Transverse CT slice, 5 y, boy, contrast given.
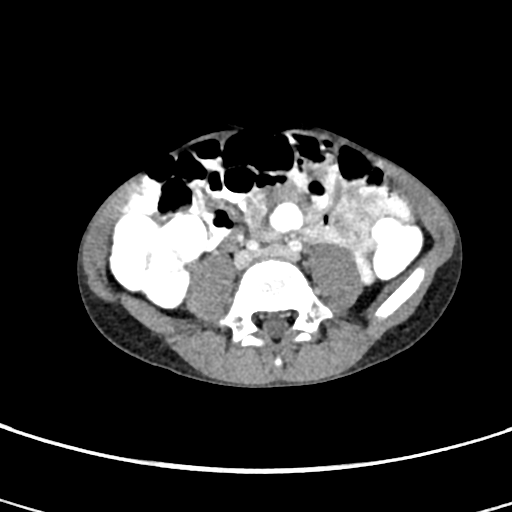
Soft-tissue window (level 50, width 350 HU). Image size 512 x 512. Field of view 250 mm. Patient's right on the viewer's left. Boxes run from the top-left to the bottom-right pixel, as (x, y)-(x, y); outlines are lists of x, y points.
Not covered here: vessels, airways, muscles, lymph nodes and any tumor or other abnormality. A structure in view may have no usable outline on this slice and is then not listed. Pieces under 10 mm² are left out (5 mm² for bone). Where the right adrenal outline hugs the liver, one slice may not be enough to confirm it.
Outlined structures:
| Label | Position |
|---|---|
| Small intestine | outline (252, 131) (301, 132) (328, 138) (339, 144) (335, 168) (343, 185) (381, 188) (391, 180) (403, 192) (413, 206) (416, 220) (410, 223) (385, 215) (374, 222) (370, 230) (374, 242) (370, 261) (371, 283) (366, 285) (362, 282) (356, 260) (349, 250) (330, 242) (310, 243) (298, 234) (306, 216) (323, 210) (330, 202) (329, 188) (315, 176) (306, 182) (306, 191) (296, 200) (280, 200) (271, 209) (268, 223) (283, 235) (281, 239) (270, 243) (249, 239) (234, 251) (215, 249) (206, 253) (209, 233) (198, 212) (196, 189) (175, 173) (175, 153) (210, 138) |
| Large intestine | outline (168, 155) (174, 157) (173, 173) (193, 187) (196, 210) (207, 232) (203, 251) (185, 264) (189, 280) (182, 301) (174, 308) (159, 305) (144, 293) (123, 285) (114, 276) (109, 260) (114, 222) (129, 198) (135, 180) (145, 169); outline (312, 178) (320, 180) (326, 186) (329, 192) (327, 204) (317, 211) (307, 213) (303, 223) (296, 229) (288, 233) (282, 233) (276, 230) (270, 222) (270, 215) (274, 207) (278, 203) (284, 201) (297, 202) (308, 191) (307, 184); (337, 145)-(385, 187); (371, 217)-(423, 280) |
| Bones | outline (271, 260) (288, 262) (296, 267) (315, 297) (331, 312) (331, 316) (319, 321) (316, 329) (308, 333) (309, 339) (296, 340) (303, 332) (293, 328) (299, 315) (296, 309) (255, 311) (250, 319) (256, 330) (250, 335) (262, 342) (260, 345) (244, 346) (241, 340) (234, 340) (232, 328) (220, 321) (229, 313) (246, 271) (257, 263); (274, 358)-(281, 365); outline (418, 268) (421, 268) (423, 270) (423, 278) (411, 295) (385, 317) (376, 315) (378, 308) |
| Skin surface | outline (213, 124) (234, 124) (247, 129) (273, 124) (309, 124) (324, 128) (402, 166) (428, 186) (451, 213) (461, 240) (461, 271) (457, 286) (435, 324) (410, 347) (380, 363) (337, 379) (291, 387) (232, 387) (192, 379) (141, 361) (109, 341) (90, 318) (78, 285) (78, 250) (86, 226) (100, 203) (121, 182) (164, 158) (197, 130) |